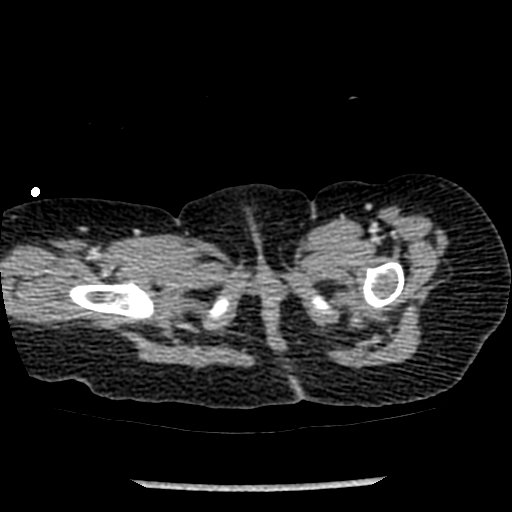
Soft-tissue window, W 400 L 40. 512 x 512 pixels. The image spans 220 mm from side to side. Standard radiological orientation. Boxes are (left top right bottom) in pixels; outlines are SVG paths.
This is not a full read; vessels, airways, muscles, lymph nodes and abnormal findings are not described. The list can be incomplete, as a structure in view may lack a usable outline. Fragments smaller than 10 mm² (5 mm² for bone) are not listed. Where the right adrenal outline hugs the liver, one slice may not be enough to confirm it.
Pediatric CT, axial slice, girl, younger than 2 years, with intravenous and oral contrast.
On this slice:
- Right proximal femur: outline M90 284L135 286L151 301L152 310L150 314L145 317L110 313L81 305L70 296V290Z; 3.8 cm²
- Left proximal femur: outline M387 262H395L401 267L403 273V284L400 292L392 301L385 305L377 306L370 303L366 298L364 292V282L369 269L375 268Z; 2.6 cm²
- Other bones: (210 298 228 317); (313 297 327 309)
- Skin surface: outline M405 174H430L462 187L484 209L510 251V304L462 377L438 395L385 407L298 403L219 409L181 403L138 402L104 397L69 381L42 379L27 367L22 358L1 305L4 300L0 240L1 216L26 200L35 197H86L174 209L211 192L243 184L314 191L339 182L380 181Z